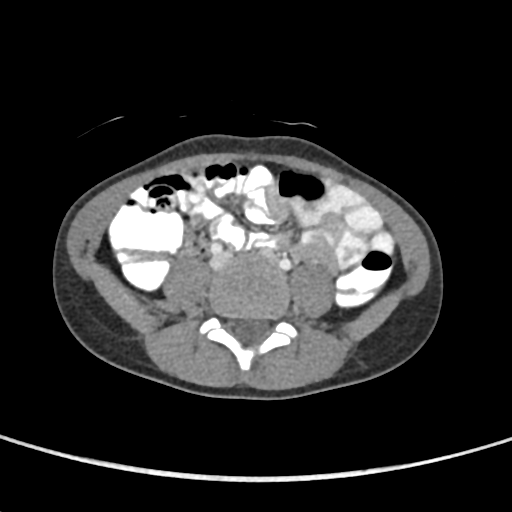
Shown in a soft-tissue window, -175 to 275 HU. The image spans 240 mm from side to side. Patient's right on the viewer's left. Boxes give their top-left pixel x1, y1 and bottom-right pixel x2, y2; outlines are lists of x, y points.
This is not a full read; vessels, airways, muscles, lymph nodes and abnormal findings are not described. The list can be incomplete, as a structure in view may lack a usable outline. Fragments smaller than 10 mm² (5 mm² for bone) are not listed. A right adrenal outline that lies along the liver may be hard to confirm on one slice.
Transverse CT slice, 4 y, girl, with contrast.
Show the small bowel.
Outline [211, 161, 261, 163, 273, 174, 282, 168, 292, 168, 342, 184, 360, 194, 379, 211, 395, 239, 394, 252, 392, 254, 382, 248, 368, 249, 352, 268, 336, 276, 311, 263, 295, 263, 286, 253, 274, 248, 234, 250, 219, 240, 210, 244, 210, 254, 205, 260, 189, 259, 184, 250, 196, 242, 196, 234, 186, 228, 177, 209, 176, 191, 166, 183, 154, 184, 147, 190, 145, 205, 129, 196, 151, 178].
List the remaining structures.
- Large bowel: outline [156, 185, 168, 186, 175, 193, 175, 208, 183, 221, 183, 236, 164, 279, 155, 289, 148, 291, 125, 277, 110, 243, 108, 227, 127, 199, 133, 199, 147, 209, 148, 193]; x1=335 y1=250 x2=392 y2=306
- Bone: outline [212, 318, 215, 318, 219, 322, 220, 327, 234, 338, 243, 350, 251, 350, 253, 352, 248, 369, 241, 368, 236, 355, 225, 344, 210, 339, 207, 336, 207, 332, 202, 333, 200, 331, 201, 326]; outline [282, 322, 289, 324, 295, 330, 296, 334, 289, 339, 289, 343, 273, 347, 261, 353, 259, 351, 259, 347, 276, 330, 277, 325]
- Body surface (skin): outline [210, 134, 286, 134, 304, 138, 378, 180, 419, 213, 437, 244, 443, 286, 435, 325, 411, 357, 377, 377, 327, 391, 286, 399, 231, 399, 190, 393, 129, 373, 100, 359, 76, 339, 60, 313, 52, 274, 55, 243, 67, 212, 80, 196, 108, 177, 183, 140]